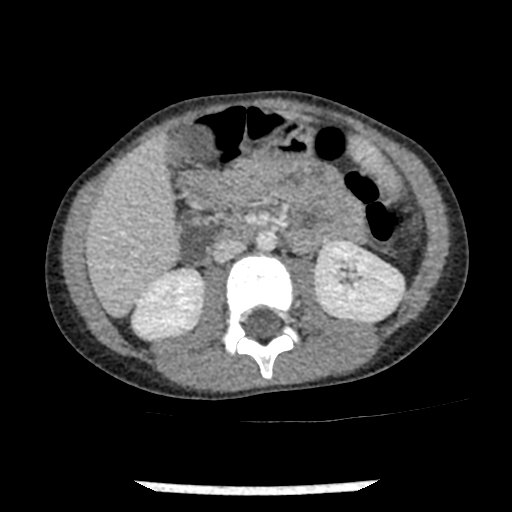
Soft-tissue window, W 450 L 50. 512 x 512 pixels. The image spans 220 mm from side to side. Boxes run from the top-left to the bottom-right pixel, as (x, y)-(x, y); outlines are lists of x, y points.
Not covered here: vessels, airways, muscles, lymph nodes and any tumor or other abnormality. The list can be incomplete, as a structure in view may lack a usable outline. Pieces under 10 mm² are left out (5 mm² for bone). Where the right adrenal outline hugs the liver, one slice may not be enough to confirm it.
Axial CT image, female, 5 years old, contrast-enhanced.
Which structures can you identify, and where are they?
Liver: outline (157, 136) (166, 137) (164, 157) (177, 236) (176, 257) (170, 267) (144, 288) (128, 312) (114, 317) (100, 302) (90, 279) (87, 229) (96, 201) (117, 166) (138, 146)
Gallbladder: (174, 125)-(215, 161)
Spleen: outline (351, 132) (368, 140) (394, 165) (399, 172) (404, 185) (404, 193) (401, 198) (394, 200) (385, 198) (379, 183) (351, 156) (348, 150) (348, 135)
Stomach: (272, 122)-(312, 155)
Duodenum: outline (183, 210) (191, 210) (215, 219) (236, 218) (257, 226) (259, 229) (250, 243) (235, 238) (222, 239) (215, 245) (208, 261) (200, 266) (188, 266) (184, 265) (180, 260) (178, 240) (178, 218)
Small intestine: outline (267, 143) (279, 156) (312, 157) (337, 169) (344, 188) (362, 208) (366, 229) (363, 243) (331, 239) (314, 253) (299, 256) (286, 237) (290, 211) (286, 202) (227, 217) (216, 217) (186, 204) (179, 173) (189, 166) (190, 160) (224, 169)
Large intestine: outline (171, 140) (175, 143) (187, 162) (187, 167) (181, 169) (177, 174) (177, 180) (183, 195) (181, 199) (175, 199) (172, 195) (172, 185) (166, 153) (168, 143); outline (238, 103) (264, 106) (282, 114) (287, 120) (275, 130) (267, 141) (221, 168) (216, 165) (217, 147) (212, 130) (206, 124) (191, 121) (197, 116); (314, 126)-(345, 162); outline (350, 170) (357, 170) (367, 174) (377, 185) (379, 196) (392, 212) (395, 222) (394, 234) (390, 242) (379, 243) (370, 235) (367, 228) (364, 208) (349, 192) (343, 180) (344, 174)
Right kidney: outline (181, 268) (195, 269) (204, 283) (204, 301) (197, 323) (191, 331) (176, 337) (161, 340) (142, 338) (131, 323) (132, 312) (138, 300) (160, 276)
Left kidney: outline (333, 241) (353, 243) (391, 265) (402, 275) (405, 283) (403, 296) (387, 317) (376, 322) (354, 321) (330, 315) (321, 307) (314, 286) (315, 267) (322, 247)
Skeleton: outline (260, 255) (275, 258) (285, 268) (291, 284) (291, 302) (286, 310) (262, 303) (255, 305) (240, 315) (242, 319) (238, 323) (246, 338) (262, 346) (281, 336) (287, 327) (297, 337) (296, 341) (292, 341) (291, 349) (280, 352) (275, 357) (269, 378) (262, 375) (259, 364) (250, 355) (240, 354) (236, 350) (230, 352) (224, 341) (230, 325) (227, 281) (231, 269) (243, 258)
Outer skin contour: outline (270, 91) (302, 92) (347, 106) (402, 133) (431, 156) (455, 195) (467, 237) (467, 274) (457, 302) (439, 327) (412, 352) (390, 367) (354, 381) (233, 399) (199, 400) (159, 395) (110, 375) (74, 348) (60, 330) (49, 304) (45, 281) (46, 249) (62, 199) (86, 168) (134, 126) (159, 110) (185, 100) (241, 97)